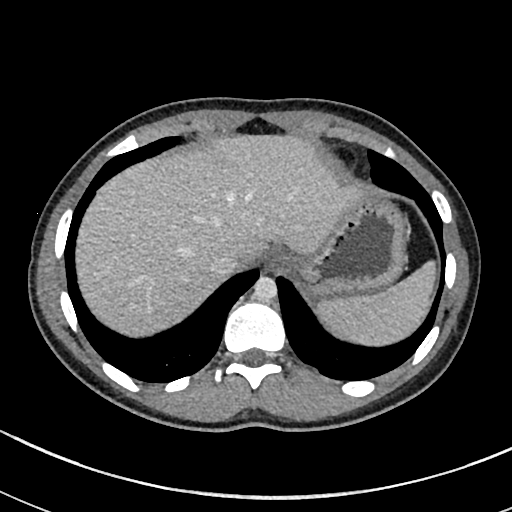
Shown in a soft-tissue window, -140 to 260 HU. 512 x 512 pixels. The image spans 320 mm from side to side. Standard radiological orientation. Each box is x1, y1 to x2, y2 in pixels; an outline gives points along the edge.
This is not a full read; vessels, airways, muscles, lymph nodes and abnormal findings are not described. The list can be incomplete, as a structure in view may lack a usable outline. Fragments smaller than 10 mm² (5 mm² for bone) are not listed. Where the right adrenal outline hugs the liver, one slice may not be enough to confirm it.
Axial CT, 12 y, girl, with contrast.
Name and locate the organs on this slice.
Vertebral canal: outline [252, 348, 258, 348, 265, 354, 265, 361, 262, 365, 257, 367, 251, 367, 244, 363, 243, 357, 245, 352]
Right lung: outline [163, 138, 177, 140, 174, 145, 130, 163, 108, 177, 95, 190, 81, 214, 73, 246, 73, 269, 75, 283, 87, 311, 104, 328, 124, 338, 147, 340, 187, 320, 231, 278, 251, 270, 258, 275, 229, 308, 217, 348, 206, 363, 196, 371, 170, 381, 147, 381, 106, 360, 82, 330, 68, 290, 66, 241, 76, 207, 104, 165, 121, 154]
Left lung: outline [280, 278, 291, 284, 322, 330, 344, 344, 363, 348, 386, 348, 399, 344, 418, 330, 434, 305, 433, 321, 415, 350, 392, 369, 364, 379, 337, 379, 303, 361, 290, 344, 278, 293, 277, 280]; outline [371, 150, 398, 164, 427, 193, 441, 221, 441, 237, 439, 241, 434, 234, 434, 230, 428, 218, 413, 197, 387, 189, 374, 181, 371, 175, 372, 165, 368, 157, 368, 152]
Esophagus: outline [274, 246, 281, 246, 287, 248, 295, 253, 299, 257, 301, 262, 299, 266, 294, 269, 290, 269, 268, 265, 265, 263, 265, 253, 268, 249]
Liver: outline [250, 135, 283, 135, 306, 140, 318, 150, 336, 175, 373, 195, 355, 201, 323, 241, 308, 254, 282, 243, 269, 245, 258, 260, 227, 276, 190, 314, 167, 329, 144, 337, 128, 337, 100, 322, 80, 292, 75, 267, 78, 228, 98, 191, 113, 176, 144, 160, 207, 142]
Spleen: outline [432, 259, 437, 273, 429, 303, 415, 328, 399, 341, 383, 346, 356, 344, 336, 337, 320, 323, 315, 313, 316, 304, 320, 300, 380, 292]
Stomach: outline [374, 197, 393, 202, 405, 220, 406, 251, 401, 274, 389, 285, 375, 291, 320, 298, 311, 296, 298, 272, 303, 261, 322, 247, 354, 205]
Bone: outline [68, 210, 71, 211, 71, 218, 67, 231, 67, 236, 65, 239, 63, 251, 61, 255, 57, 257, 55, 252, 56, 230, 61, 217]; outline [62, 292, 65, 292, 67, 294, 73, 307, 76, 318, 75, 330, 68, 323, 61, 308, 60, 297]; outline [104, 363, 109, 364, 124, 373, 138, 389, 136, 391, 132, 391, 114, 381, 103, 370, 102, 365]; outline [131, 135, 135, 138, 137, 144, 136, 147, 120, 153, 108, 155, 108, 152, 110, 150]; x1=165 y1=377 x2=189 y2=392; x1=215 y1=370 x2=221 y2=381; outline [248, 303, 267, 306, 278, 315, 284, 333, 283, 345, 278, 350, 272, 352, 258, 347, 251, 347, 240, 352, 232, 352, 227, 348, 225, 331, 228, 319, 234, 311]; outline [232, 363, 238, 363, 252, 368, 259, 367, 264, 364, 275, 364, 278, 365, 281, 369, 278, 372, 269, 373, 265, 375, 259, 384, 255, 388, 253, 388, 247, 379, 240, 373, 226, 372, 228, 366]; outline [356, 381, 367, 381, 373, 384, 374, 387, 369, 393, 363, 396, 351, 396, 343, 391, 342, 387, 345, 384, 348, 382]; x1=385 y1=148 x2=393 y2=156; outline [436, 326, 438, 328, 438, 334, 433, 345, 417, 363, 413, 363, 417, 349, 430, 331]; outline [434, 191, 439, 192, 448, 203, 451, 212, 451, 219, 448, 222, 445, 222, 442, 219, 436, 207, 432, 198, 432, 194]; outline [448, 254, 451, 254, 453, 256, 456, 268, 454, 281, 451, 287, 448, 287, 445, 277, 446, 259]
Body surface (skin): outline [214, 96, 319, 98, 363, 108, 401, 131, 456, 188, 471, 216, 479, 244, 481, 264, 477, 296, 469, 327, 455, 356, 437, 379, 418, 395, 384, 413, 334, 429, 282, 431, 247, 427, 221, 432, 194, 431, 156, 423, 108, 401, 77, 378, 51, 350, 30, 307, 28, 268, 36, 225, 52, 192, 79, 158, 122, 122, 170, 102]